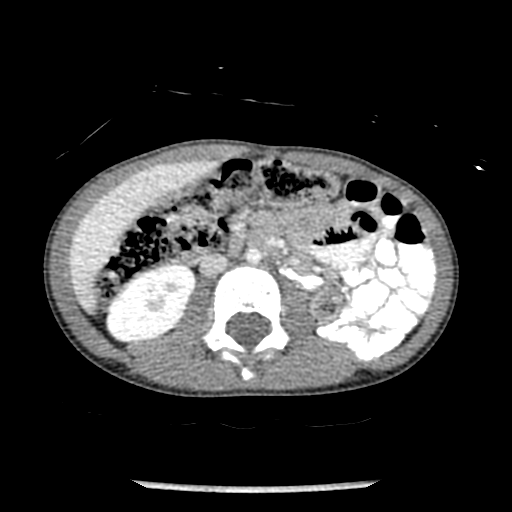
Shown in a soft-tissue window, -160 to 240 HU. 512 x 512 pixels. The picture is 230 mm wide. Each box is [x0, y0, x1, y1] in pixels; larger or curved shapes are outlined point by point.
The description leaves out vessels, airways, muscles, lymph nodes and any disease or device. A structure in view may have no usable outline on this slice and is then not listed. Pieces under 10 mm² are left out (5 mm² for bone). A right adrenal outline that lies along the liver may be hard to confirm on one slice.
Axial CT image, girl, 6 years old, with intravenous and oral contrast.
Outlined structures:
Liver: outline 183,161 212,161 216,167 160,196 124,230 99,271 93,310 90,314 85,313 77,302 70,271 70,245 82,220 106,192 124,179 154,166; 13.5 cm²
Large intestine: outline 252,157 293,162 326,172 337,179 340,192 324,203 273,207 252,213 235,225 232,234 220,247 186,260 151,267 100,305 97,283 104,261 114,243 138,216 163,196 200,180 227,161; [304, 289, 345, 327]; 30.3 cm²
Right kidney: outline 173,265 185,266 195,279 181,317 168,330 152,337 114,339 106,323 106,314 119,291 140,273; 9.6 cm²
Small intestine: outline 353,176 365,177 385,188 417,218 427,234 435,265 435,290 422,321 401,342 369,360 359,357 341,341 325,341 319,336 322,326 338,319 344,312 345,298 339,290 323,287 314,293 301,291 277,269 267,251 256,245 230,257 220,251 221,244 246,218 273,209 324,204 336,199 342,192 344,181; 42.4 cm²
Bones: outline 247,267 262,270 275,281 280,305 283,308 278,314 278,323 287,340 281,349 270,347 257,350 259,343 272,332 272,321 257,311 237,311 226,320 224,332 242,348 235,350 222,347 214,350 208,345 205,336 215,322 215,312 211,308 214,306 216,288 226,273; [224, 351, 236, 361]; [243, 371, 249, 377]
Skin surface: outline 196,139 336,150 360,158 420,192 441,216 458,263 454,306 431,348 409,368 382,382 348,391 298,396 171,395 120,379 82,355 60,328 44,284 44,252 58,213 84,183 106,168 162,146